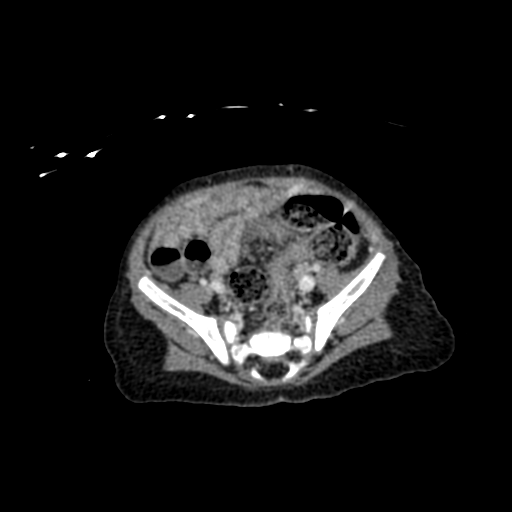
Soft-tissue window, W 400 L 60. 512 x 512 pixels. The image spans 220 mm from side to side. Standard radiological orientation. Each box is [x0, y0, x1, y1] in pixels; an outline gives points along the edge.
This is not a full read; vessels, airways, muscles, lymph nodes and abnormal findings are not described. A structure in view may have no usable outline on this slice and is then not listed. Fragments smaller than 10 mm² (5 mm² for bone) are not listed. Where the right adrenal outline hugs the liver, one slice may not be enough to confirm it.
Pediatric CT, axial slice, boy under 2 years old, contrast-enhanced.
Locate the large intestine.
Outline 298,192 335,196 353,212 360,233 355,253 348,264 337,266 301,259 290,268 288,317 283,320 275,313 265,315 263,308 272,290 269,274 272,256 299,236 295,230 278,223 275,211 286,197; about 11.3 cm² on this slice.
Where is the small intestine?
Outline 279,182 308,184 321,191 298,190 286,194 273,208 272,217 276,224 296,235 283,245 256,237 250,243 247,255 241,259 242,264 255,264 268,275 270,290 263,301 239,305 228,295 226,277 212,269 192,283 171,283 149,266 148,253 154,228 176,208 223,190 244,185 264,188; about 20.5 cm² on this slice.
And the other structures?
Rectum: [264, 315, 281, 329]
Skeleton: outline 144,276 164,293 182,305 198,314 211,317 216,321 219,334 225,344 227,352 226,363 222,362 215,355 202,337 192,327 158,305 139,288 138,283; [224, 321, 236, 342]; outline 262,332 279,332 283,335 289,336 290,348 282,354 272,356 263,356 258,353 250,352 242,359 241,362 237,361 233,357 231,350 232,346 241,346 244,344 249,346 250,339 255,334 259,334; [252, 370, 259, 377]; [285, 362, 304, 378]; [294, 336, 311, 353]; [306, 319, 310, 330]; outline 378,252 384,257 371,281 362,293 344,310 331,329 322,347 319,350 316,350 314,345 318,309 336,296
Outer skin contour: outline 270,163 300,164 320,170 350,189 381,218 417,266 449,324 453,335 450,354 431,369 308,402 244,407 131,399 116,382 105,343 104,322 120,260 133,230 163,194 185,180 229,168